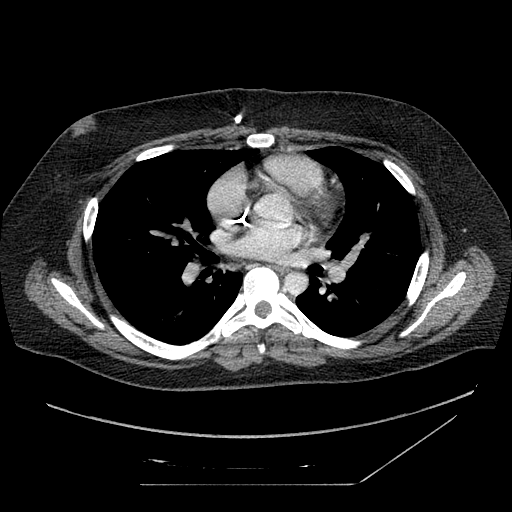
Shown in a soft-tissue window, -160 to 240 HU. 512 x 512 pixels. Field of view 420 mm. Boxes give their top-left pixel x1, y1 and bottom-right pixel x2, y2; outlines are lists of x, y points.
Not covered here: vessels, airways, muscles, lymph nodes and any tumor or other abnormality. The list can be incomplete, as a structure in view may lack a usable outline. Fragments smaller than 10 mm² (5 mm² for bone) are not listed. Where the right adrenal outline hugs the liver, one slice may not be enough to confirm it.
Axial CT image, 16-year-old boy, IV and oral contrast given.
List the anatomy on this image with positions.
[{"structure": "spinal canal", "location": ["outline [260, 301, 268, 303, 270, 308, 268, 314, 262, 317, 255, 313, 255, 307, 257, 303]"]},
{"structure": "right lung", "location": ["outline [242, 149, 255, 152, 224, 171, 207, 190, 205, 205, 213, 228, 207, 236, 208, 242, 202, 245, 218, 258, 209, 266, 214, 272, 220, 270, 224, 274, 235, 272, 241, 275, 237, 294, 213, 326, 198, 339, 181, 344, 157, 339, 137, 328, 119, 311, 100, 280, 92, 249, 99, 205, 119, 178, 137, 162, 177, 150] with a hole [185, 217, 199, 233, 195, 240, 172, 225] with a hole [151, 229, 172, 233, 180, 243, 172, 246, 168, 240, 153, 236, 149, 232] with a hole [195, 253, 208, 266, 187, 287, 180, 276] with a hole [209, 275, 212, 281, 208, 284, 204, 280]"], "area": "about 133.1 cm² on this slice"},
{"structure": "left lung", "location": ["outline [330, 146, 345, 148, 382, 165, 411, 198, 419, 230, 419, 255, 405, 295, 384, 319, 355, 335, 334, 335, 325, 331, 296, 303, 310, 285, 309, 267, 314, 264, 322, 268, 316, 277, 320, 284, 317, 292, 328, 302, 337, 300, 330, 286, 340, 284, 346, 278, 346, 273, 372, 233, 363, 231, 340, 259, 334, 257, 326, 245, 344, 218, 346, 192, 337, 173, 308, 152]"], "area": "about 88.7 cm² on this slice"},
{"structure": "heart", "location": ["outline [275, 152, 308, 156, 329, 168, 341, 184, 345, 203, 341, 219, 324, 249, 308, 260, 274, 264, 234, 257, 224, 246, 208, 209, 209, 190, 223, 173, 246, 159]"], "area": "about 82.3 cm² on this slice"},
{"structure": "esophagus", "location": ["x1=278 y1=267 x2=288 y2=275"]},
{"structure": "skeleton", "location": ["outline [53, 280, 57, 280, 68, 286, 83, 307, 100, 322, 102, 326, 99, 327, 96, 325, 82, 311, 65, 299, 57, 290, 52, 281]", "outline [93, 199, 97, 203, 97, 212, 95, 216, 93, 229, 89, 236, 85, 237, 84, 213, 88, 203]", "outline [113, 318, 116, 318, 146, 336, 165, 344, 173, 346, 185, 346, 193, 342, 207, 343, 198, 351, 185, 357, 178, 359, 169, 359, 166, 357, 161, 357, 139, 347, 129, 340, 117, 328, 113, 321]", "outline [163, 146, 169, 146, 170, 148, 158, 155, 145, 159, 138, 159, 138, 156, 146, 150, 160, 148]", "outline [262, 267, 274, 273, 278, 292, 294, 304, 309, 321, 323, 332, 350, 340, 355, 344, 348, 348, 335, 347, 307, 337, 300, 332, 295, 333, 276, 321, 265, 327, 246, 324, 226, 337, 221, 334, 216, 335, 214, 328, 244, 291, 246, 275, 252, 269] with a hole [263, 299, 270, 304, 272, 311, 265, 318, 260, 318, 255, 314, 254, 308]", "outline [254, 134, 269, 134, 272, 136, 273, 141, 267, 146, 253, 146, 248, 142, 248, 138]", "outline [386, 161, 397, 166, 405, 174, 413, 187, 412, 192, 407, 190, 385, 165]", "outline [461, 272, 464, 273, 465, 278, 460, 288, 453, 295, 443, 297, 436, 301, 426, 313, 424, 318, 412, 330, 403, 334, 418, 320, 429, 302, 439, 294]", "outline [423, 254, 427, 256, 428, 260, 427, 272, 417, 297, 413, 302, 411, 302, 408, 296, 408, 289, 418, 261]"]},
{"structure": "outer skin contour", "location": ["outline [225, 88, 336, 90, 372, 94, 414, 106, 441, 124, 494, 190, 510, 221, 510, 289, 492, 346, 463, 353, 437, 365, 365, 381, 249, 389, 214, 388, 208, 391, 164, 391, 138, 387, 20, 346, 12, 332, 1, 290, 1, 221, 11, 199, 51, 144, 73, 123, 101, 110]"]}]